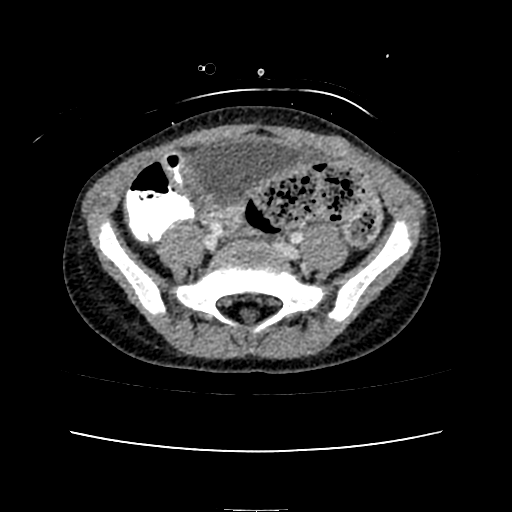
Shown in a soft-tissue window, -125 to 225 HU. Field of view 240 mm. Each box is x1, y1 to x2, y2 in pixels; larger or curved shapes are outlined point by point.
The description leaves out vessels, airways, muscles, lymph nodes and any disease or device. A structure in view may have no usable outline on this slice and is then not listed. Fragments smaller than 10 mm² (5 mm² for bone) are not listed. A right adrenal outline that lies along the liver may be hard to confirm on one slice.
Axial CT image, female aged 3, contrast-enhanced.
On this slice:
- Large bowel: outline [153, 160, 163, 163, 172, 185, 190, 200, 194, 216, 192, 219, 174, 222, 156, 241, 142, 243, 128, 230, 123, 214, 123, 201, 128, 184, 135, 173, 144, 164]; outline [330, 161, 359, 167, 377, 190, 383, 217, 377, 235, 369, 244, 363, 247, 350, 244, 342, 228, 332, 221, 313, 221, 271, 236, 257, 236, 246, 229, 242, 212, 251, 193, 295, 170]; area 26.4 cm²
- Small bowel: outline [171, 150, 179, 150, 183, 153, 183, 172, 189, 184, 197, 194, 201, 202, 201, 205, 198, 209, 195, 208, 192, 199, 180, 190, 172, 181, 167, 166, 162, 158, 165, 153]; area 1.9 cm²
- Bladder: outline [254, 136, 289, 142, 312, 152, 316, 159, 309, 165, 261, 183, 233, 205, 218, 207, 209, 204, 188, 178, 184, 166, 186, 157, 205, 146]; area 12.7 cm²
- Bone: outline [106, 223, 111, 228, 120, 247, 127, 256, 155, 284, 164, 307, 163, 311, 156, 313, 149, 311, 142, 304, 136, 291, 122, 271, 100, 248, 100, 233, 102, 226]; outline [230, 268, 267, 270, 275, 274, 285, 272, 303, 285, 319, 288, 322, 293, 321, 298, 312, 307, 288, 313, 259, 330, 256, 329, 283, 306, 283, 302, 275, 295, 259, 291, 242, 291, 219, 297, 215, 307, 228, 323, 212, 314, 194, 309, 179, 299, 177, 290, 181, 286, 194, 285, 212, 272]; outline [398, 222, 402, 222, 407, 230, 407, 237, 409, 240, 407, 251, 384, 268, 366, 286, 351, 311, 343, 319, 337, 320, 331, 317, 329, 314, 336, 305, 338, 293, 341, 288, 377, 256]
- Body surface (skin): outline [236, 104, 287, 106, 329, 120, 405, 170, 426, 192, 439, 231, 437, 270, 416, 314, 381, 347, 345, 363, 298, 373, 215, 373, 179, 369, 142, 361, 121, 351, 94, 331, 76, 309, 64, 278, 64, 244, 74, 205, 88, 180, 108, 162, 171, 124, 206, 110]